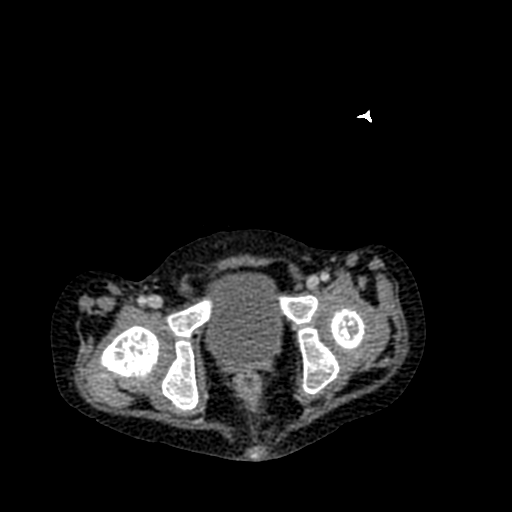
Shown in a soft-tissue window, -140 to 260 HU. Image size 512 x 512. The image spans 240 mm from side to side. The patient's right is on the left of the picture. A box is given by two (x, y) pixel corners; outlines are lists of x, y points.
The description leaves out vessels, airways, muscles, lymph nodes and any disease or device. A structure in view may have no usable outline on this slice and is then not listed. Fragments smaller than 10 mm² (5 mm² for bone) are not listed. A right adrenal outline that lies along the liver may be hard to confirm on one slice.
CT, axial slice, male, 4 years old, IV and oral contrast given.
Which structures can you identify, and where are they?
Urinary bladder at outline (244, 270) (272, 278) (277, 291) (280, 335) (275, 361) (270, 367) (232, 370) (220, 365) (207, 345) (207, 327) (214, 312) (208, 285) (228, 274). The rectum is at (232, 370)-(263, 412). Right femoral head at (101, 326)-(158, 377). The left femoral head is at (331, 309)-(363, 348). The other bones are at (162, 340)-(197, 409); outline (205, 300) (210, 303) (209, 317) (203, 323) (194, 328) (188, 337) (176, 335) (170, 328) (167, 321) (168, 317) (172, 314) (176, 314) (186, 310); (280, 296)-(317, 323); (298, 327)-(339, 393). Skin surface at outline (234, 229) (270, 230) (329, 249) (378, 245) (398, 255) (416, 282) (425, 318) (423, 352) (401, 394) (382, 409) (352, 421) (297, 451) (261, 461) (225, 459) (130, 437) (98, 423) (67, 402) (56, 383) (50, 345) (53, 311) (65, 287) (77, 276) (90, 271) (105, 271) (129, 278) (143, 276) (184, 244) (209, 233).